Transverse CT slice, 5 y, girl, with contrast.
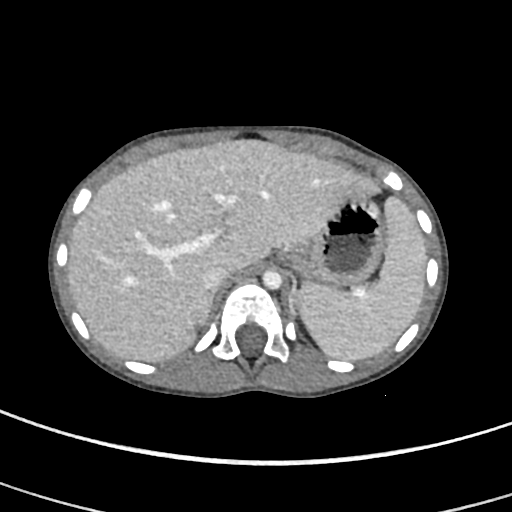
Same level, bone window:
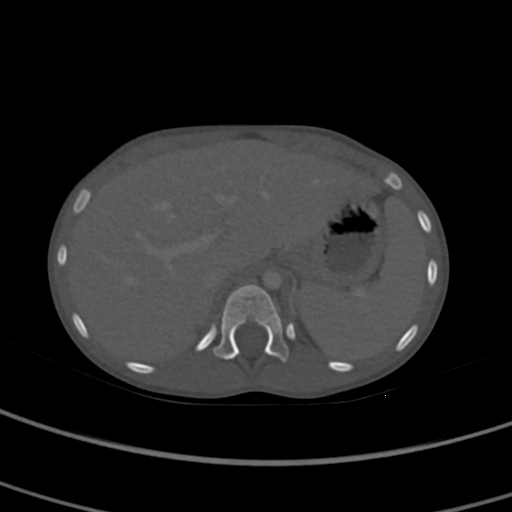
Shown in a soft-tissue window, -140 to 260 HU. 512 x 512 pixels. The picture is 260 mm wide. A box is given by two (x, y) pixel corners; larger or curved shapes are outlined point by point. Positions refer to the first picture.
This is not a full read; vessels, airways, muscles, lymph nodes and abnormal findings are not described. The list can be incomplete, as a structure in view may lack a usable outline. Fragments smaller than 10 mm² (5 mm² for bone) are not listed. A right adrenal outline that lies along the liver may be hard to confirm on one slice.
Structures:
Vertebral canal at (236, 326)-(266, 356). Liver: outline (236, 140) (281, 146) (333, 162) (366, 177) (381, 192) (349, 195) (315, 232) (237, 271) (225, 273) (216, 267) (207, 269) (201, 276) (201, 282) (209, 293) (203, 320) (191, 344) (176, 357) (152, 363) (123, 359) (110, 353) (97, 341) (72, 297) (68, 259) (76, 221) (97, 191) (119, 173) (166, 154). Spleen at outline (391, 197) (398, 198) (411, 212) (424, 243) (426, 270) (419, 305) (407, 327) (385, 350) (352, 361) (330, 357) (305, 325) (294, 297) (304, 282) (355, 297) (363, 296) (376, 284) (382, 273) (386, 250) (385, 203). Stomach at outline (358, 194) (366, 196) (376, 205) (382, 219) (382, 251) (373, 272) (358, 284) (340, 286) (317, 281) (295, 271) (289, 262) (289, 248) (312, 237) (347, 199). Right adrenal: (206, 294)-(214, 316). The left adrenal is at (288, 274)-(296, 315). Bone: (57, 244)-(67, 265); (72, 313)-(88, 338); (73, 189)-(91, 213); (126, 361)-(154, 373); (195, 324)-(216, 351); outline (245, 285) (261, 288) (273, 302) (281, 321) (281, 338) (287, 347) (288, 353) (285, 361) (264, 351) (268, 340) (267, 331) (254, 320) (251, 314) (236, 328) (234, 333) (239, 353) (231, 359) (224, 359) (213, 352) (222, 338) (222, 313) (226, 301) (233, 291); (286, 322)-(295, 339); (328, 361)-(353, 372); (384, 172)-(402, 189); (395, 324)-(417, 351); (417, 210)-(431, 233); (427, 259)-(437, 285). The body surface (skin) is at outline (205, 125) (323, 128) (351, 138) (391, 160) (416, 182) (441, 224) (448, 269) (445, 295) (437, 318) (422, 344) (406, 361) (374, 381) (323, 396) (291, 397) (255, 391) (197, 398) (137, 387) (105, 371) (82, 352) (60, 319) (48, 274) (50, 240) (64, 202) (90, 171) (124, 144) (160, 130).